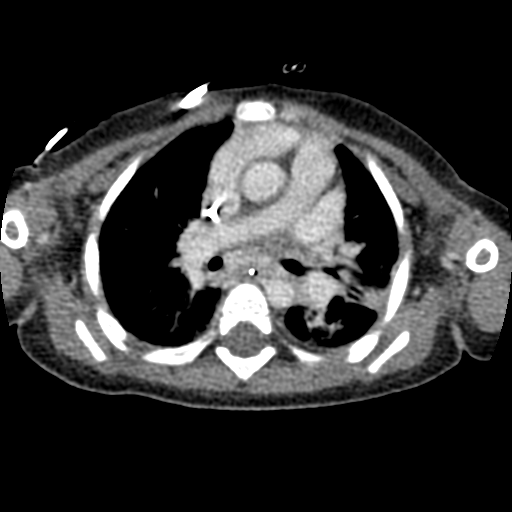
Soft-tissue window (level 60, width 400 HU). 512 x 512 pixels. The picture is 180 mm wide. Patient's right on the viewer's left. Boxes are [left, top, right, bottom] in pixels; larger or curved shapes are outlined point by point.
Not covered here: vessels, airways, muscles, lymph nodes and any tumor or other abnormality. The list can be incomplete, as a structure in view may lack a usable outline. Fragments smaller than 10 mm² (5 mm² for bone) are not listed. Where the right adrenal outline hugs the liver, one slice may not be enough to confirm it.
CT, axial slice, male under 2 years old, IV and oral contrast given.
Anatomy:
Right lung: outline 222,122 230,124 230,131 208,161 199,210 196,215 177,224 179,231 172,242 172,255 166,263 167,269 181,279 181,304 173,310 169,331 173,333 185,328 189,334 176,343 153,342 129,330 108,301 100,261 102,228 115,202 141,168 181,135
Heart: outline 264,121 308,126 329,142 344,191 343,231 336,242 321,247 303,247 245,241 216,232 206,221 202,200 216,151 240,127
Spinal canal: [226, 322, 264, 358]
Esophagus: [232, 262, 271, 285]
Left lung: outline 336,297 365,306 376,314 372,324 356,339 342,345 321,346 298,338 286,327 284,314 290,307 301,307 308,318 308,323 311,326 316,326 322,321 329,304; outline 339,146 351,151 371,175 395,224 397,257 389,280 382,287 373,287 362,281 362,269 356,259 356,250 344,236 347,195 335,153
Bones: [2, 209, 28, 248]; [75, 320, 105, 360]; [84, 234, 98, 294]; [97, 308, 126, 350]; outline 136,159 138,159 138,161 132,175 112,201 103,217 100,218 99,208 108,191 119,176; outline 199,340 203,342 208,340 208,342 190,361 186,361 179,364 169,364 150,361 144,357 147,354 157,350 180,348; outline 268,346 273,348 274,353 266,362 246,379 239,377 219,357 216,352 216,349 218,347 224,347 233,356 248,358 256,356 264,348; [220, 284, 271, 334]; [238, 102, 274, 120]; [294, 349, 320, 362]; [348, 332, 379, 362]; outline 369,160 372,160 380,169 399,203 403,219 401,229 398,226 392,209 370,170 368,164; outline 404,331 408,332 409,334 407,343 382,363 376,371 371,372 368,369 368,367; [384, 256, 408, 321]; [466, 238, 498, 272]
Skin surface: outline 258,83 285,83 341,92 380,108 424,138 470,186 510,210 511,272 507,303 510,311 490,347 488,358 476,359 464,353 454,367 421,385 358,402 283,410 218,410 81,389 55,377 27,354 1,310 1,304 4,304 0,282 0,222 4,208 1,199 19,171 49,148 140,102 184,89